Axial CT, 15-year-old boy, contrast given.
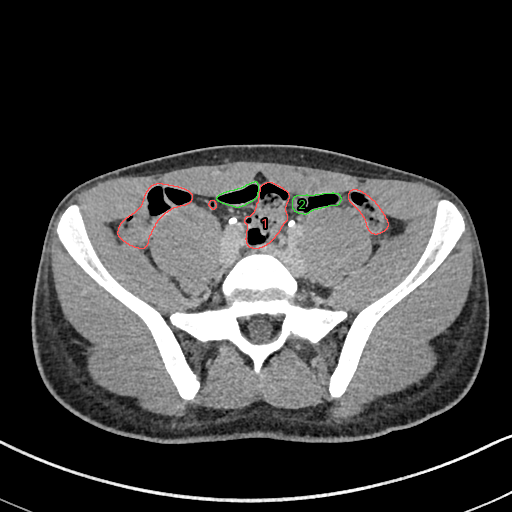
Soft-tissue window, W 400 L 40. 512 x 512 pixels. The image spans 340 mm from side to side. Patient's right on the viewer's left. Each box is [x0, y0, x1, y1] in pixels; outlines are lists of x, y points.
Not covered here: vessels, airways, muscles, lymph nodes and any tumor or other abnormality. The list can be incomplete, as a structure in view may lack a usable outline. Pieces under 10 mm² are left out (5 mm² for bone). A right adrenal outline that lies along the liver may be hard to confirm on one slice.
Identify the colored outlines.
1: large intestine
2: small intestine
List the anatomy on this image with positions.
Large intestine: outline 156,183 184,188 192,194 192,199 185,205 172,208 157,221 144,248 134,247 118,236 118,227 126,217 141,205 148,188; [208, 200, 216, 209]; [244, 182, 289, 248]; outline 352,189 362,191 374,200 379,206 388,222 388,226 384,231 374,234 368,230 364,218 348,199 348,193
Small intestine: outline 254,181 256,181 258,184 257,196 255,199 245,205 235,207 222,203 216,199 216,197 223,192 240,188; [292, 192, 341, 214]
Bones: outline 72,205 77,206 91,246 106,271 125,290 153,308 171,330 188,367 199,383 198,390 191,399 184,399 179,394 146,323 88,274 61,241 57,226 64,212; outline 276,299 286,299 290,305 308,310 317,308 332,312 343,311 346,316 316,342 290,332 283,343 265,357 257,372 253,359 228,338 202,341 173,324 170,319 175,313 197,314 227,309 236,300 252,302 with a hole 258,312 282,312 286,315 281,334 275,341 253,345 241,335 236,317; [222, 254, 297, 296]; outline 442,200 452,203 460,213 464,222 463,231 441,263 375,323 349,383 340,396 334,397 329,391 330,379 338,365 353,321 362,310 399,285 415,267 431,237 438,203
Skin surface: outline 232,144 287,144 330,150 428,178 447,188 461,201 471,218 481,249 489,299 489,327 479,371 459,401 413,427 357,441 308,443 254,437 169,444 125,437 100,429 55,399 36,365 31,313 44,238 59,203 80,184 112,170 179,152